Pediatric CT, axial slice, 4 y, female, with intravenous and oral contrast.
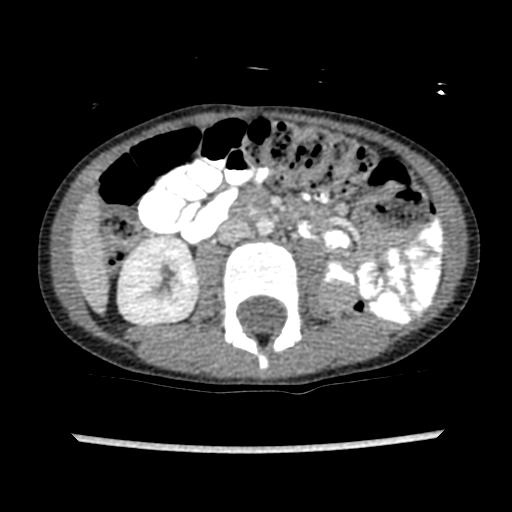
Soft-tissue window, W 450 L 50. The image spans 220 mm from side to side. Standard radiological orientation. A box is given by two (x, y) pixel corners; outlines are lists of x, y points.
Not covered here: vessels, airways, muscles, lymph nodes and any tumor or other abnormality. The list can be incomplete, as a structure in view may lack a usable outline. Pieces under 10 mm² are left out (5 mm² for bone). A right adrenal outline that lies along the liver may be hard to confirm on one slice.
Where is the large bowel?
Outline (241, 114) (290, 118) (347, 132) (385, 146) (404, 159) (422, 179) (436, 202) (437, 212) (422, 228) (400, 241) (374, 243) (356, 228) (348, 200) (340, 188) (277, 186) (271, 182) (265, 169) (241, 147) (233, 147) (221, 161) (198, 154) (158, 177) (138, 200) (139, 239) (126, 254) (118, 277) (110, 279) (99, 179) (105, 167) (129, 146) (150, 135) (190, 122); (310, 300)-(369, 324).
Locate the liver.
Outline (95, 182) (97, 183) (98, 221) (103, 241) (107, 281) (107, 296) (103, 314) (96, 312) (84, 295) (74, 271) (71, 253) (72, 227) (76, 212).
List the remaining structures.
Right kidney: outline (159, 235) (175, 236) (186, 243) (198, 278) (198, 293) (192, 310) (185, 317) (163, 324) (137, 325) (128, 321) (118, 309) (118, 279) (131, 251) (141, 242)
Small bowel: outline (234, 148) (248, 153) (276, 187) (340, 190) (353, 227) (371, 244) (392, 245) (404, 241) (423, 230) (436, 215) (439, 216) (441, 272) (428, 308) (414, 320) (398, 323) (376, 316) (361, 298) (344, 304) (322, 301) (317, 296) (325, 265) (320, 246) (308, 237) (266, 237) (238, 215) (229, 217) (210, 238) (198, 244) (174, 233) (147, 235) (142, 230) (138, 203) (160, 177) (199, 155) (215, 162) (221, 161)
Bone: outline (257, 242) (271, 242) (283, 247) (291, 255) (296, 271) (301, 336) (292, 346) (276, 351) (274, 342) (288, 317) (285, 305) (277, 298) (265, 294) (251, 295) (241, 301) (235, 311) (236, 317) (242, 331) (255, 342) (257, 352) (267, 360) (264, 368) (260, 367) (256, 354) (235, 347) (225, 340) (224, 326) (226, 263) (236, 248)
Body surface (skin): outline (199, 105) (241, 109) (306, 107) (340, 112) (394, 130) (437, 157) (463, 189) (479, 235) (475, 283) (454, 320) (424, 346) (386, 367) (287, 386) (206, 385) (142, 375) (116, 367) (72, 341) (52, 318) (38, 278) (40, 229) (54, 193) (68, 173) (105, 142) (166, 114)